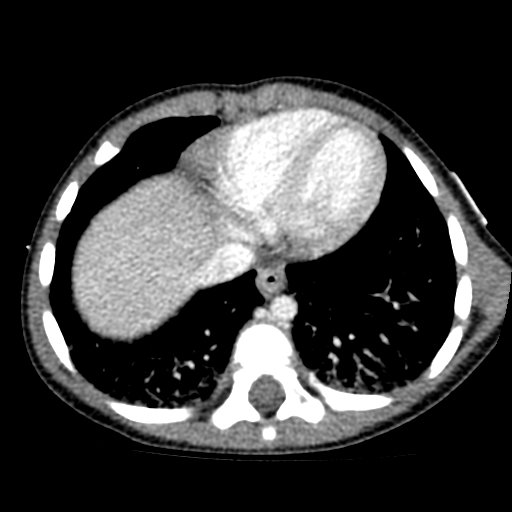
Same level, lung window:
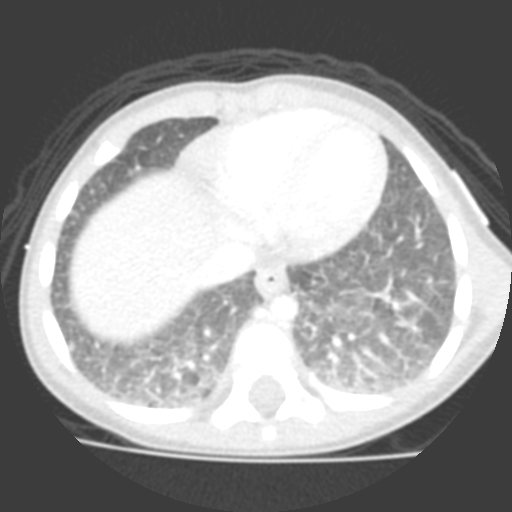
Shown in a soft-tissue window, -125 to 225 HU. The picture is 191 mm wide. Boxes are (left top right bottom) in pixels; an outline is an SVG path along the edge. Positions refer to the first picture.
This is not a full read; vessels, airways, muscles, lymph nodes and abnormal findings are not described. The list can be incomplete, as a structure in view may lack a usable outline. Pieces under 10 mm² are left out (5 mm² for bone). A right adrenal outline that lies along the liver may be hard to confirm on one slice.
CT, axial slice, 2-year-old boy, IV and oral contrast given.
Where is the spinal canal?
Outline M262 375H271L275 377L280 381L284 387V400L282 404L277 409L270 412H263L256 409L250 402L248 396L249 387L253 380Z.
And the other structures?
- Right lung: outline M206 116L215 118L217 123L191 140L169 168L139 175L102 203L87 218L74 240L69 255L68 300L65 306L91 336L97 350L104 343L110 348L118 345L133 351L123 367L113 369L105 356L97 359L96 373L83 371L72 355L75 346L66 340L51 298L58 240L64 223L83 186L122 151L134 133L168 118Z; outline M248 274H252L253 286L261 299L252 304L246 316L237 326L228 328L221 335L207 325L198 334L192 330L179 337L172 335L166 341L156 339L158 334L172 325L186 308L190 307L194 300L204 292L230 284Z
- Left lung: outline M385 140L403 155L445 224L454 272L449 325L437 346L418 343V356L404 353L381 327L375 325L367 331H373L382 350L374 351L352 330L339 329L323 347V353L318 355L314 340L319 329L302 315V293L292 287V270L297 265L317 262L332 255L367 226L381 202L388 176Z with a hole M390 277L394 296L403 300L405 291L410 290L422 300L401 312L416 320L420 329L418 334L398 326L395 323L396 313L389 306L363 295L364 291L381 289Z; (294 327 309 349)
- Heart: outline M305 106L333 110L370 128L381 143L385 175L372 210L349 238L324 255L297 260L225 236L204 197L198 165L208 142L224 128L280 110Z
- Esophagus: outline M262 263H270L275 265L284 276L285 279L283 287L280 292L276 295H264L260 291L256 283L258 266Z
- Liver: outline M172 172L193 183L222 243L190 275L188 288L192 294L189 298L155 328L124 339L100 334L83 318L74 294L72 276L78 243L101 211L139 183Z
- Bones: (39 243 54 285); (43 311 72 369); (56 182 77 219); (95 142 118 163); outline M113 402L154 409H185L188 415L184 419L179 421L166 423H144L131 420L118 413L111 406V403Z; outline M259 324L278 329L289 343L291 353L287 357V365L295 372L301 387L323 407L324 413L317 422L295 415L279 419L277 412L286 399L284 388L271 374L262 373L251 383L247 392V400L258 413L259 419L238 420L223 429L214 424L212 417L232 392L233 375L242 367L234 360L238 341L243 332Z; (263 427 275 439); outline M314 374L321 382L325 384L326 387L333 390L351 394L379 395L389 398L390 401L381 407L366 410L334 409L326 401L321 391L310 380V375Z; outline M405 148L412 151L428 169L434 179L437 189V195H433L424 185L410 162L404 150Z; (429 326 461 377); (448 216 467 264); (454 276 471 319)
- Skin surface: outline M274 76H308L340 82L375 97L396 112L453 171L494 234L510 248L511 282L507 300L510 309L488 354L457 388L403 425L357 445L322 453L248 457L172 451L132 441L98 425L61 400L41 379L28 355L21 324V287L26 255L36 224L53 189L82 147L102 125L122 110L177 86L243 82Z